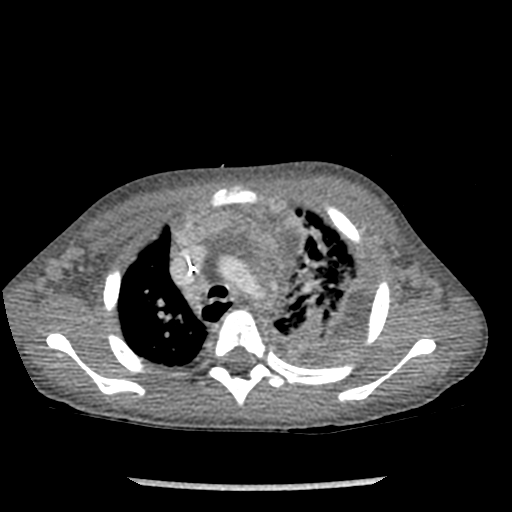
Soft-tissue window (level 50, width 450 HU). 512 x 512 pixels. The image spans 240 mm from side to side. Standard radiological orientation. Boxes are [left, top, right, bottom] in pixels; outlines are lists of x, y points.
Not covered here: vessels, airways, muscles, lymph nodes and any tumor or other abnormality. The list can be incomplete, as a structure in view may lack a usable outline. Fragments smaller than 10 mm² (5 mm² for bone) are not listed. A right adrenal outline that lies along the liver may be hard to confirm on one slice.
CT, axial slice, male, 4 years old, contrast-enhanced.
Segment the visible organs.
Right lung: outline 165,232 169,238 169,278 205,334 197,352 184,363 154,360 136,352 126,339 120,319 120,291 126,273 with a hole 159,295 164,298 168,310 173,311 175,306 178,307 188,322 186,326 155,322 152,300
Thymus: outline 228,209 238,210 243,212 245,215 241,219 227,227 206,235 185,247 176,248 174,246 174,238 176,234 187,226 214,212
Esophagus: [197, 298, 238, 324]
Spinal canal: [225, 347, 251, 373]
Left lung: outline 299,207 304,210 311,210 319,215 327,224 337,231 347,244 355,264 352,269 348,269 343,274 342,278 337,283 326,284 317,271 320,263 311,259 306,253 304,248 308,240 313,240 317,248 324,253 326,251 326,246 322,240 321,232 312,225 308,225 304,217 296,212 296,209
Skeleton: outline 51,333 61,334 69,342 79,359 98,375 106,378 125,379 134,382 144,390 143,394 140,395 135,391 119,391 111,394 104,393 98,387 90,375 70,355 59,349 51,348 48,345 46,339; [103, 272, 120, 310]; outline 110,335 118,337 138,358 142,366 140,371 133,372 118,361 110,346 108,337; outline 258,364 264,366 272,375 281,378 283,380 283,383 277,387 273,386 269,383 270,377 264,375 246,394 241,404 220,381 210,375 210,371 212,368 221,367 228,373 231,378 237,377 244,380 250,380 250,372; [213, 186, 255, 205]; [215, 310, 264, 357]; outline 271,351 282,361 297,367 303,367 307,369 322,369 351,366 351,369 344,377 333,382 321,384 305,384 301,382 291,383 283,375 269,365 267,357; outline 328,208 334,208 342,213 349,220 358,232 358,241 349,238 334,224 328,213; outline 424,338 433,340 435,347 431,352 428,354 416,355 408,359 396,371 376,386 366,397 362,399 345,399 342,401 339,399 338,396 342,392 369,384 385,376 406,356 417,341; outline 383,282 386,283 389,291 388,311 381,331 372,342 368,343 367,340 369,332 369,320 372,311 372,305 376,292 380,284
Outer skin contour: outline 291,161 334,163 373,181 392,199 421,239 471,294 483,314 487,341 479,362 465,377 420,407 365,424 279,432 192,431 125,423 86,415 41,391 22,359 2,302 7,284 41,250 96,201 133,180 179,169